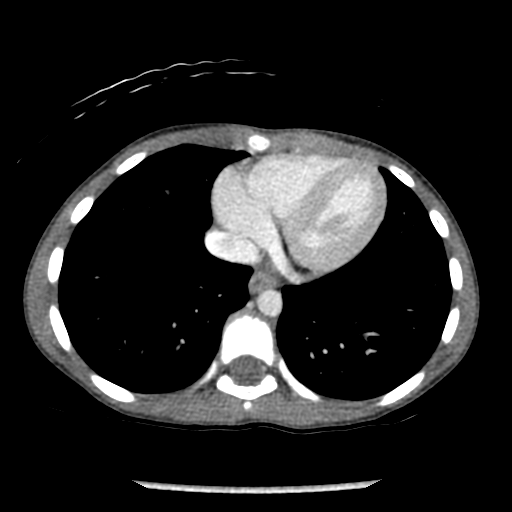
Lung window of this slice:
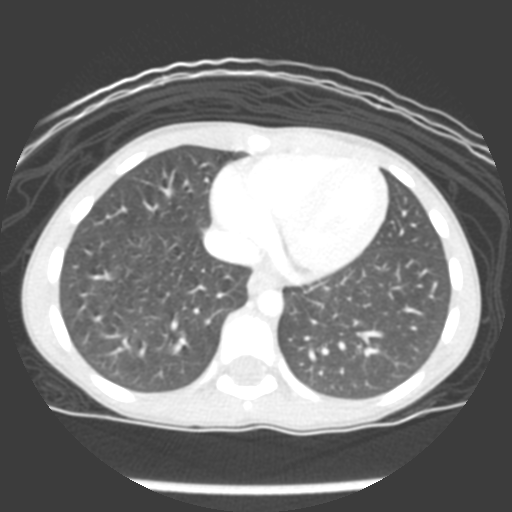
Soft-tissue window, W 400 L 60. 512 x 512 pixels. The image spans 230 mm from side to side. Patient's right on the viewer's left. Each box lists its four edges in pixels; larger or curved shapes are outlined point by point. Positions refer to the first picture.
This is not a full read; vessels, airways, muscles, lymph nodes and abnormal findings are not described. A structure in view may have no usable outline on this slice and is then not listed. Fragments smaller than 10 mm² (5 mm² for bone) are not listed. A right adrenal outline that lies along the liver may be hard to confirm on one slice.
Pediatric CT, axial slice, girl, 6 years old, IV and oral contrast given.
On this slice:
Spinal canal: left=234, top=358, right=259, bottom=385. Right lung: outline (183, 144) (244, 155) (226, 163) (213, 178) (209, 188) (211, 222) (203, 230) (202, 239) (203, 247) (214, 258) (251, 269) (245, 285) (247, 300) (225, 317) (217, 349) (196, 379) (169, 391) (134, 391) (101, 375) (74, 346) (60, 309) (60, 274) (72, 235) (94, 203) (121, 176) (147, 158) with a hole (181, 337) (186, 343) (175, 353) (173, 346). The left lung is at outline (384, 170) (415, 195) (441, 240) (451, 285) (447, 316) (435, 347) (425, 362) (404, 381) (372, 397) (334, 397) (303, 383) (290, 370) (280, 350) (277, 329) (284, 309) (282, 289) (311, 284) (361, 254) (386, 216) (388, 185) with a hole (370, 329) (381, 335) (370, 338) (366, 343) (357, 334). Heart at outline (280, 153) (333, 154) (353, 158) (369, 165) (386, 188) (385, 211) (363, 248) (336, 270) (315, 279) (298, 280) (280, 271) (214, 214) (212, 187) (224, 167) (242, 158). The esophagus is at left=250, top=269, right=280, bottom=295. The bones are at left=47, top=248, right=62, bottom=281; left=49, top=307, right=69, bottom=349; left=71, top=197, right=92, bottom=222; outline (93, 376) (98, 376) (123, 388) (131, 395) (131, 401) (120, 401) (104, 393) (94, 383) (92, 379); left=117, top=153, right=144, bottom=173; left=206, top=364, right=215, bottom=378; outline (222, 376) (227, 376) (236, 385) (239, 386) (256, 386) (265, 377) (272, 376) (276, 383) (276, 386) (274, 389) (267, 393) (262, 394) (254, 399) (246, 400) (221, 390) (217, 386) (217, 382); left=221, top=315, right=273, bottom=364; left=248, top=135, right=269, bottom=150; outline (281, 360) (287, 371) (293, 378) (315, 396) (313, 399) (301, 395) (292, 387) (284, 377) (280, 369) (279, 363); left=382, top=373, right=423, bottom=404; left=390, top=166, right=413, bottom=186; left=430, top=210, right=448, bottom=236; left=442, top=309, right=459, bottom=342; left=449, top=258, right=462, bottom=288. Skin surface: outline (211, 123) (311, 128) (350, 134) (392, 152) (429, 183) (449, 209) (465, 240) (475, 270) (479, 298) (472, 340) (459, 362) (443, 378) (409, 403) (385, 415) (333, 429) (290, 430) (257, 425) (168, 426) (112, 409) (46, 358) (28, 330) (23, 289) (34, 250) (58, 209) (91, 174) (132, 142) (173, 126).